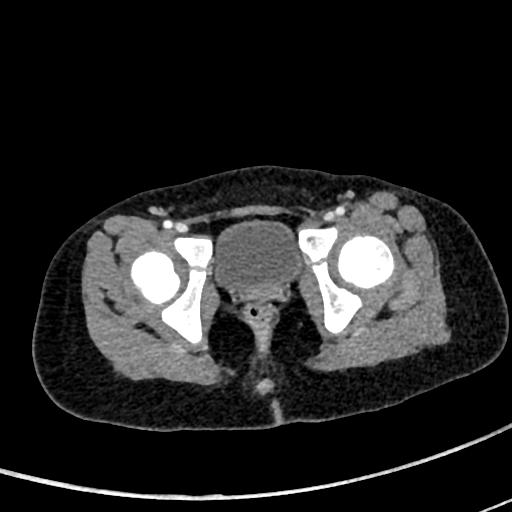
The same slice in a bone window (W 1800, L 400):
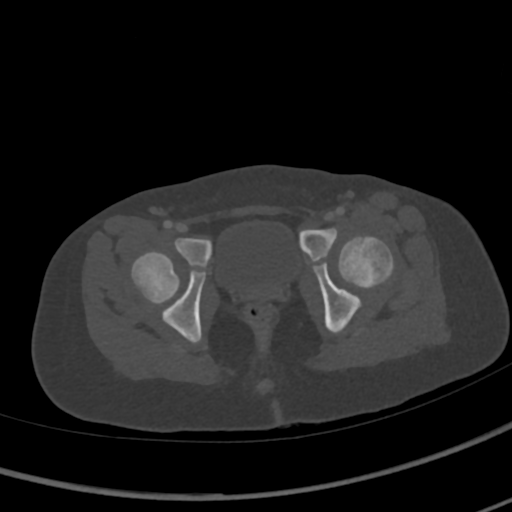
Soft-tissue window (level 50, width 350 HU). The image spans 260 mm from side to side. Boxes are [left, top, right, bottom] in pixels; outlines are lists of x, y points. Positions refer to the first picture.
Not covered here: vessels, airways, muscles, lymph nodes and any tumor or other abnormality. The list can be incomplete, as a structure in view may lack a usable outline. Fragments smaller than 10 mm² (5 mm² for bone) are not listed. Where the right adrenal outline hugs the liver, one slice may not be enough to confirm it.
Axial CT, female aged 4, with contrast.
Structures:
Right femoral head: [130, 251, 180, 304]
Urinary bladder: outline 254,220 280,222 291,231 301,258 301,270 290,280 274,287 237,290 217,285 214,267 218,236 230,226
Rectum: [244, 305, 273, 329]
Left femoral head: [338, 234, 394, 289]
Other bones: outline 191,270 205,272 205,279 199,302 201,338 194,343 162,319 163,310 170,306 186,290; [174, 238, 211, 267]; [299, 228, 337, 261]; outline 324,262 327,264 328,275 332,282 338,288 343,288 356,295 361,302 361,305 346,325 340,331 335,333 330,331 325,326 322,293 319,287 318,279 312,267 315,265 318,266
Skin surface: outline 259,165 371,176 437,198 458,211 481,241 510,304 510,340 496,359 472,375 380,411 261,431 140,431 87,421 59,407 48,396 36,374 32,335 46,271 63,242 98,213 140,192